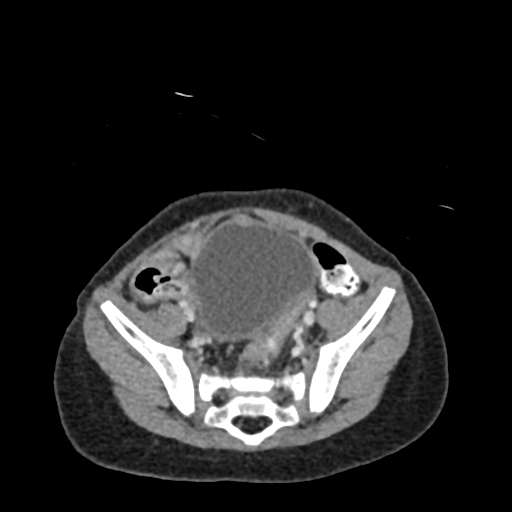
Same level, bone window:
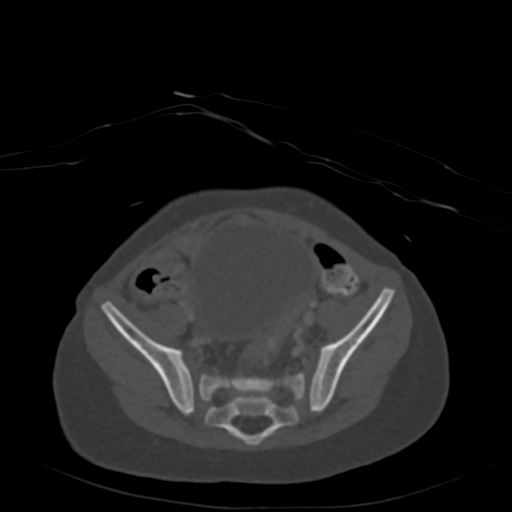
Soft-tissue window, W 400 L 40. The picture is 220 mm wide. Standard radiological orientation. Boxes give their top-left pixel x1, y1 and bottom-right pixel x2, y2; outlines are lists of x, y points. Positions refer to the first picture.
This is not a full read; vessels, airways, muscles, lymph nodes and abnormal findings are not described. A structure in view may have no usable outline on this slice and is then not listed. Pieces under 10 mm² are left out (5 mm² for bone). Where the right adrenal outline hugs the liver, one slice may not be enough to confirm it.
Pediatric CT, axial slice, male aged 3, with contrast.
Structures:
[{"structure": "small intestine", "location": ["outline [207, 222, 210, 222, 212, 226, 197, 248, 190, 267, 192, 300, 177, 298, 145, 304, 135, 299, 129, 292, 129, 280, 138, 267, 171, 239]"]},
{"structure": "urinary bladder", "location": ["outline [236, 218, 264, 222, 296, 237, 311, 254, 317, 276, 313, 286, 301, 298, 263, 325, 245, 336, 226, 339, 211, 334, 204, 326, 196, 305, 191, 274, 194, 258, 205, 239, 219, 225]"]},
{"structure": "large intestine", "location": ["outline [314, 288, 316, 289, 316, 295, 307, 303, 301, 319, 293, 328, 275, 359, 263, 367, 244, 367, 240, 365, 238, 362, 238, 354, 247, 340, 285, 310, 305, 297]", "x1=310 y1=240 x2=360 y2=297"]},
{"structure": "bones", "location": ["outline [107, 301, 111, 302, 137, 328, 154, 341, 181, 350, 182, 359, 189, 370, 192, 381, 194, 408, 192, 412, 185, 414, 176, 406, 153, 366, 115, 328, 101, 308, 101, 305]", "outline [299, 373, 302, 373, 304, 376, 304, 390, 300, 399, 295, 398, 294, 391, 290, 387, 285, 388, 282, 386, 271, 387, 267, 391, 240, 391, 232, 385, 228, 387, 220, 386, 211, 393, 208, 400, 205, 400, 200, 396, 199, 383, 203, 374, 209, 377, 218, 377, 228, 380, 239, 377, 269, 380, 284, 375, 293, 377]", "outline [238, 396, 253, 396, 257, 398, 264, 396, 278, 407, 293, 405, 296, 409, 297, 421, 290, 425, 279, 427, 254, 445, 247, 444, 242, 439, 232, 435, 225, 428, 205, 421, 209, 408, 212, 406, 226, 405] with a hole [238, 414, 251, 416, 268, 415, 273, 420, 273, 423, 259, 434, 247, 435, 242, 433, 229, 421, 233, 416]", "outline [384, 287, 393, 289, 394, 293, 383, 315, 345, 364, 329, 402, 321, 411, 311, 411, 310, 386, 321, 347, 344, 336, 362, 318]"]},
{"structure": "skin surface", "location": ["outline [262, 188, 301, 190, 328, 202, 392, 253, 415, 277, 435, 311, 446, 347, 448, 386, 439, 414, 419, 437, 405, 447, 370, 463, 308, 481, 174, 481, 123, 473, 89, 461, 72, 446, 63, 430, 53, 382, 60, 342, 82, 290, 129, 236, 171, 202, 204, 191]"]}]